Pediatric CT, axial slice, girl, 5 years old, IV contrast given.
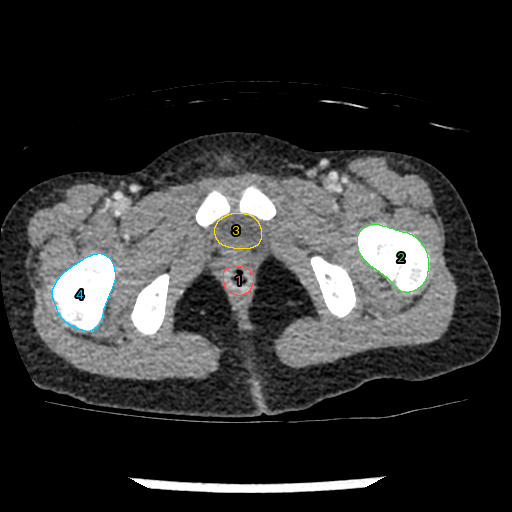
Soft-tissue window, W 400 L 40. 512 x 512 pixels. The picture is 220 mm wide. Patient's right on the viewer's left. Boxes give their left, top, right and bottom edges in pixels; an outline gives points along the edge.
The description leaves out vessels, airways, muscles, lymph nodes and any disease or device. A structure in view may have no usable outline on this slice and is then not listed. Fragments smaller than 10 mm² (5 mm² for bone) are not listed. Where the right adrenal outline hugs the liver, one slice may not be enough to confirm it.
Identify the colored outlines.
1: rectum
2: left proximal femur
3: urinary bladder
4: right proximal femur
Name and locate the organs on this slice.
Urinary bladder: left=214, top=213, right=261, bottom=248; 2.7 cm²
Rectum: left=223, top=266, right=253, bottom=295; 1.4 cm²
Right proximal femur: outline (97, 253) (104, 254) (111, 259) (115, 280) (103, 309) (101, 322) (96, 328) (85, 331) (68, 324) (60, 317) (51, 293) (56, 280) (64, 271) (83, 258); 6.6 cm²
Left proximal femur: outline (369, 224) (379, 224) (407, 232) (423, 244) (428, 257) (428, 271) (427, 277) (420, 287) (409, 292) (400, 291) (362, 258) (357, 247) (357, 235) (363, 227); 6.3 cm²
Other bones: left=131, top=274, right=169, bottom=334; left=196, top=191, right=230, bottom=226; left=239, top=187, right=276, bottom=220; outline (316, 256) (329, 264) (339, 266) (345, 270) (351, 280) (356, 299) (355, 304) (350, 311) (342, 317) (333, 314) (328, 309) (324, 301) (320, 285) (310, 262) (311, 259)
Skin surface: outline (224, 132) (264, 134) (315, 150) (390, 150) (419, 158) (437, 169) (461, 198) (496, 285) (500, 320) (488, 352) (467, 366) (436, 377) (373, 381) (307, 409) (255, 417) (192, 417) (107, 408) (64, 397) (42, 387) (22, 358) (1, 304) (4, 300) (0, 272) (1, 218) (27, 191) (46, 180) (81, 171) (128, 172) (186, 140)